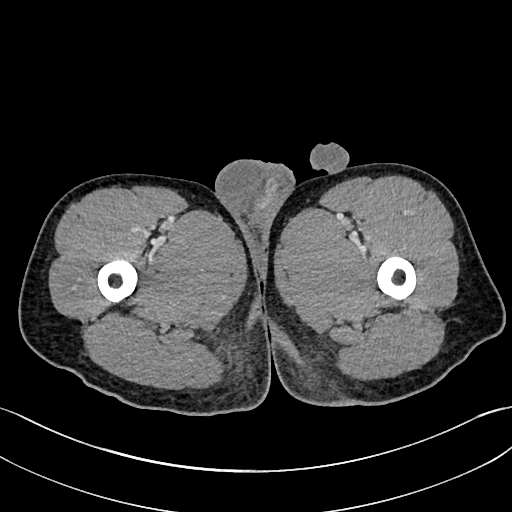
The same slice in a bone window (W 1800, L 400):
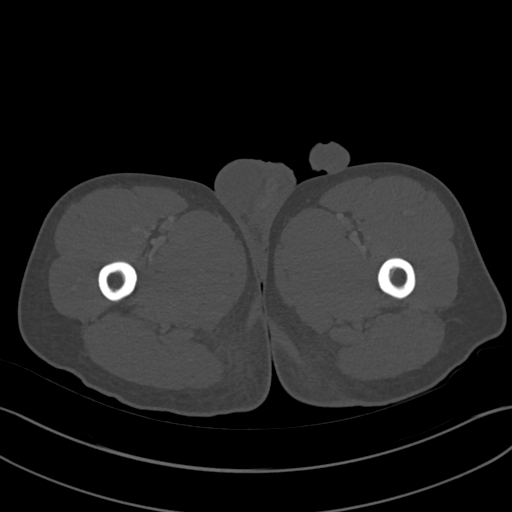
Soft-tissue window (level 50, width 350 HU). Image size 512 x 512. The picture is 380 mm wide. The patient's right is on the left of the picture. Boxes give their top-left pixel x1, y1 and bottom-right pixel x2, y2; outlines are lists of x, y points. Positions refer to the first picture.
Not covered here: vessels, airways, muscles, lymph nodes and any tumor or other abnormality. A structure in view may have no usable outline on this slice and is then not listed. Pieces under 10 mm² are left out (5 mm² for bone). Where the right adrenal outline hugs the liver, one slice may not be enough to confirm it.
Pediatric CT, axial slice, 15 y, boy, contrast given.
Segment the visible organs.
| Structure | Location |
|---|---|
| Gonad (testis) | outline [242, 159, 282, 164, 294, 175, 293, 186, 281, 199, 271, 216, 262, 223, 255, 222, 246, 214, 235, 213, 217, 194, 214, 187, 221, 170, 229, 163] |
| Bones | x1=97 y1=260 x2=137 y2=301; x1=377 y1=257 x2=416 y2=299 |
| Skin surface | outline [322, 144, 341, 147, 356, 164, 390, 162, 426, 172, 447, 188, 465, 216, 481, 259, 503, 303, 505, 321, 495, 336, 476, 347, 433, 386, 393, 403, 330, 407, 301, 401, 274, 382, 261, 402, 251, 409, 215, 415, 183, 415, 127, 405, 47, 362, 27, 344, 18, 321, 22, 281, 48, 213, 71, 189, 111, 174, 149, 174, 210, 184, 227, 165, 237, 160, 281, 164, 297, 178, 305, 180, 314, 173, 312, 151] |